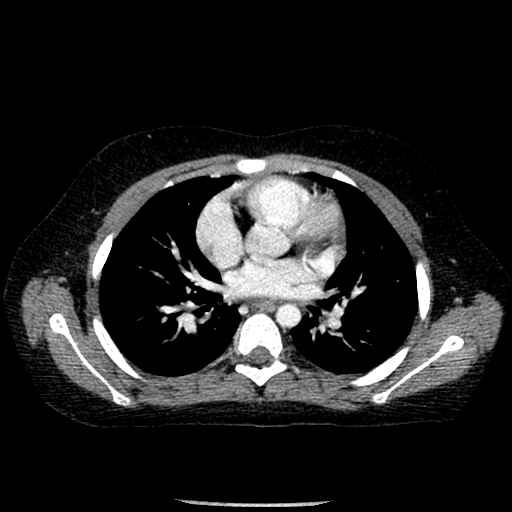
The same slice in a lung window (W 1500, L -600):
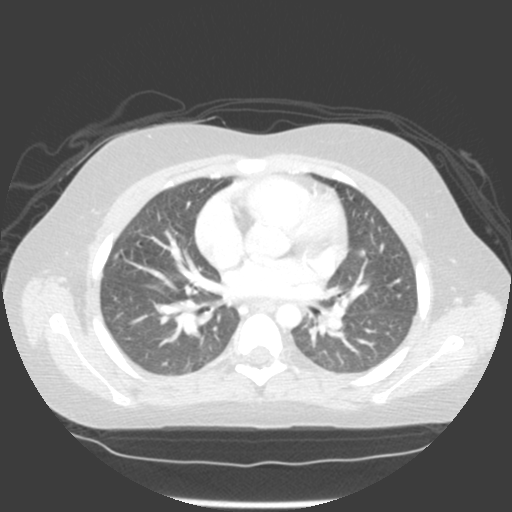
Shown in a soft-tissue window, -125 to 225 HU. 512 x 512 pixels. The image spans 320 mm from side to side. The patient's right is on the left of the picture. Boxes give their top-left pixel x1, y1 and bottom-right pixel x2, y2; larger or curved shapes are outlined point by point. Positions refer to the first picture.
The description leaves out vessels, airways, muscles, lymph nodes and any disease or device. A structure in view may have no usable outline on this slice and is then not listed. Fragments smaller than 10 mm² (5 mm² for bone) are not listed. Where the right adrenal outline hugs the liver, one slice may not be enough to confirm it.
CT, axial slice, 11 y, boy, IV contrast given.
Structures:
[{"structure": "right lung", "location": ["outline [228, 177, 231, 182, 204, 203, 195, 217, 193, 228, 195, 245, 217, 271, 217, 280, 201, 273, 202, 269, 194, 264, 185, 250, 182, 251, 168, 230, 164, 232, 167, 244, 153, 235, 149, 237, 169, 251, 179, 273, 187, 280, 183, 289, 188, 296, 204, 291, 217, 298, 199, 303, 191, 298, 172, 303, 154, 302, 153, 306, 160, 314, 161, 324, 170, 319, 176, 324, 173, 332, 159, 343, 160, 346, 173, 342, 181, 332, 203, 341, 199, 328, 222, 305, 237, 311, 237, 326, 223, 350, 198, 369, 178, 375, 154, 373, 133, 361, 122, 350, 104, 322, 100, 308, 104, 265, 122, 231, 157, 194, 196, 178, 213, 180] with a hole [130, 261, 157, 269, 174, 286, 171, 288, 148, 272, 139, 270] with a hole [144, 314, 146, 317, 140, 322, 131, 322]"], "area": "about 58.3 cm² on this slice"},
{"structure": "heart", "location": ["outline [272, 175, 305, 178, 322, 186, 334, 197, 344, 221, 344, 249, 332, 275, 315, 287, 279, 296, 248, 295, 225, 283, 204, 258, 196, 239, 196, 223, 204, 205, 223, 189, 243, 180]"], "area": "about 57.2 cm² on this slice"},
{"structure": "spinal canal", "location": ["x1=251 y1=348 x2=269 y2=363"]},
{"structure": "esophagus", "location": ["x1=251 y1=300 x2=274 y2=312"]},
{"structure": "left lung", "location": ["outline [317, 177, 348, 184, 363, 194, 402, 242, 415, 275, 417, 307, 407, 334, 386, 357, 363, 371, 334, 371, 315, 363, 298, 348, 292, 334, 292, 329, 304, 321, 303, 327, 307, 329, 313, 347, 317, 335, 326, 334, 338, 338, 347, 348, 358, 353, 344, 334, 342, 317, 348, 305, 368, 288, 368, 284, 363, 282, 366, 262, 346, 291, 338, 285, 329, 286, 328, 281, 348, 253, 348, 227, 338, 194] with a hole [358, 339, 366, 339, 374, 344, 370, 347, 361, 344, 357, 341]", "x1=322 y1=299 x2=333 y2=306"], "area": "about 44.5 cm² on this slice"},
{"structure": "skeleton", "location": ["outline [54, 314, 60, 314, 63, 317, 71, 338, 85, 360, 104, 380, 107, 381, 115, 391, 127, 398, 128, 401, 123, 399, 119, 402, 116, 402, 114, 400, 111, 390, 82, 361, 70, 341, 63, 334, 55, 332, 52, 329, 49, 320]", "outline [109, 236, 111, 236, 111, 246, 109, 252, 101, 268, 94, 275, 92, 273, 92, 266, 95, 256, 102, 243]", "outline [96, 320, 106, 331, 125, 362, 135, 373, 134, 376, 123, 370, 106, 352, 94, 330, 94, 321]", "outline [276, 362, 283, 364, 285, 366, 284, 369, 270, 376, 260, 385, 257, 384, 250, 377, 236, 370, 236, 366, 239, 364, 242, 366, 256, 368, 260, 370, 262, 368, 268, 368]", "x1=238 y1=160 x2=265 y2=173", "x1=238 y1=314 x2=281 y2=356", "x1=333 y1=171 x2=353 y2=183", "outline [402, 350, 406, 350, 403, 359, 386, 376, 378, 381, 365, 385, 358, 385, 354, 382, 366, 376]", "outline [452, 335, 458, 336, 463, 340, 463, 343, 459, 349, 450, 350, 443, 353, 432, 360, 426, 366, 412, 374, 404, 381, 395, 386, 382, 403, 376, 403, 372, 400, 372, 397, 375, 394, 380, 394, 390, 389, 410, 372, 431, 358, 440, 349, 443, 343]", "x1=416 y1=265 x2=430 y2=316"]},
{"structure": "outer skin contour", "location": ["outline [171, 124, 203, 125, 253, 135, 326, 124, 360, 126, 404, 141, 430, 163, 468, 227, 510, 274, 510, 297, 493, 350, 477, 383, 454, 415, 442, 421, 379, 427, 96, 427, 66, 417, 46, 401, 22, 359, 2, 298, 12, 259, 27, 235, 103, 147, 131, 132]"]}]